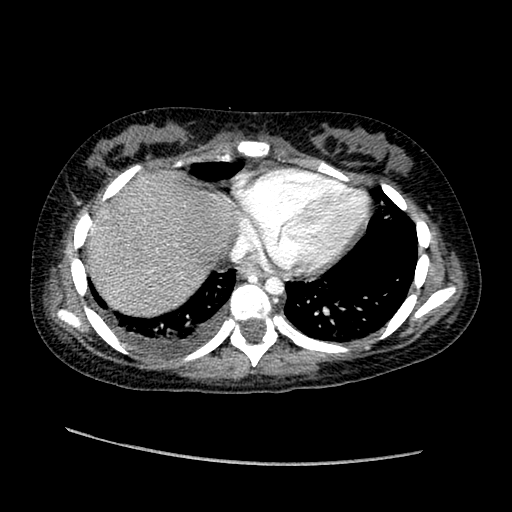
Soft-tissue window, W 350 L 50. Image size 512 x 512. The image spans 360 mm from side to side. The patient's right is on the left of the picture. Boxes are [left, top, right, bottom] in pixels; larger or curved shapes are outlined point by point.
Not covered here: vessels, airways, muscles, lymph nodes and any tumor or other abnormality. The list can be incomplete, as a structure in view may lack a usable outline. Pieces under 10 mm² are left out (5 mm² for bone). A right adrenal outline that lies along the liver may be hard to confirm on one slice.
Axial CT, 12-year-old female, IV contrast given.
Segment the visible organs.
Spinal canal: [241, 318, 265, 340]
Right lung: outline 229,270 233,271 235,282 228,298 214,313 201,321 194,323 189,320 179,329 174,329 165,326 159,320 155,325 143,331 129,328 120,321 121,316 155,320 177,310 201,287 211,274 223,273; [191, 162, 240, 180]; 15.4 cm²
Left lung: outline 376,189 381,190 415,225 417,258 407,293 380,327 361,337 341,341 311,337 297,328 284,313 286,284 318,279 356,245 366,233 376,209 373,195; 53.7 cm²
Heart: outline 259,163 284,163 306,168 362,188 373,197 371,216 353,243 330,266 311,278 289,280 281,277 247,244 229,190 234,176 241,169; 59.5 cm²
Esophagus: [246, 270, 257, 280]
Right breast: outline 182,106 225,110 230,120 219,135 203,145 170,155 150,154 129,163 80,206 69,203 57,192 55,183 59,174 80,146 95,133 138,111; 39.0 cm²
Left breast: outline 308,111 359,114 401,131 418,144 438,167 442,178 441,193 435,198 422,200 395,183 332,165 296,148 288,139 287,125 295,114; 38.5 cm²
Liver: outline 168,170 197,176 227,196 236,209 236,230 226,259 211,269 185,300 157,315 131,315 108,305 92,281 87,263 90,231 102,209 133,178 147,172; 80.9 cm²
Bones: [58, 310, 79, 326]; [71, 259, 86, 294]; [74, 214, 91, 247]; outline 86,309 95,312 102,319 115,336 119,345 124,349 126,352 125,353 110,345 95,330 87,318 85,312; outline 137,165 140,168 123,186 113,195 104,199 103,197 108,186 118,176; outline 275,316 281,316 287,324 306,337 337,345 343,348 343,350 339,352 310,350 295,343 275,325 274,331 277,334 275,341 253,366 246,354 231,342 231,336 236,327 234,326 215,348 202,356 191,359 188,358 212,339 224,322 230,319 233,320 237,326 247,345 260,345 264,342 262,338 266,332 266,320 269,319 272,322; [230, 284, 269, 319]; [238, 142, 268, 156]; outline 321,163 324,163 340,172 347,179 343,180 322,171 319,171 318,167; outline 384,184 394,189 403,198 406,203 405,209 399,207 384,192 382,188; outline 412,296 415,298 415,301 411,310 404,320 390,334 385,337 382,337 391,319 398,312 407,299; [415, 255, 428, 285]; [416, 221, 430, 247]; outline 447,288 454,288 454,292 420,317 416,316 416,313 430,298
Skin surface: outline 170,106 244,112 347,112 383,122 411,138 432,158 449,182 477,253 481,291 475,313 463,332 439,353 375,377 332,387 278,393 128,389 88,377 61,361 41,338 30,306 32,245 43,204 68,159 95,132 129,114